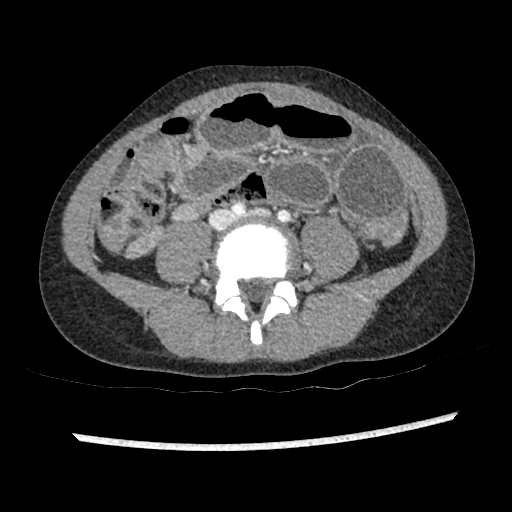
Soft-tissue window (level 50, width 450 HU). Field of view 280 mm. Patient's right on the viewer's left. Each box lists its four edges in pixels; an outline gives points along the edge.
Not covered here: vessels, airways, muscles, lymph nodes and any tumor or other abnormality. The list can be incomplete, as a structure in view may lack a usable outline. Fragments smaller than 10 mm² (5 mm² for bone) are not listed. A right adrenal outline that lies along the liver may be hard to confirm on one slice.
Axial CT image, 9 y, girl, contrast-enhanced.
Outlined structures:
[{"structure": "small intestine", "location": ["outline (258, 89) (264, 90) (274, 102) (293, 101) (344, 116) (355, 128) (354, 141) (357, 144) (384, 146) (403, 174) (403, 207) (387, 217) (370, 220) (350, 214) (334, 197) (318, 207) (295, 205) (277, 198) (266, 181) (265, 171) (281, 158) (298, 153) (282, 139) (259, 146) (252, 154) (256, 164) (214, 194) (209, 199) (211, 210) (191, 221) (171, 220) (166, 205) (141, 189) (106, 182) (123, 150) (150, 134) (166, 117) (184, 115) (196, 118) (218, 100)", "outline (153, 224) (159, 224) (163, 227) (163, 232) (157, 246) (152, 251) (141, 257) (124, 257) (123, 255) (126, 250) (146, 228)"], "area": "72.3 cm²"},
{"structure": "large intestine", "location": ["outline (108, 185) (128, 186) (151, 196) (164, 207) (163, 218) (145, 227) (118, 255) (111, 253) (102, 244) (96, 230) (98, 203)", "outline (252, 170) (257, 170) (263, 176) (266, 185) (273, 197) (273, 201) (263, 205) (254, 205) (242, 202) (236, 202) (223, 207) (216, 207) (213, 205) (212, 199) (214, 196) (239, 181)", "outline (405, 207) (409, 211) (409, 221) (407, 229) (403, 236) (390, 247) (386, 248) (376, 241) (364, 238) (355, 226) (355, 223) (358, 221) (371, 222) (384, 220) (396, 215)"], "area": "17.6 cm²"},
{"structure": "bones", "location": ["outline (245, 225) (274, 228) (286, 240) (287, 268) (281, 279) (293, 287) (296, 303) (287, 313) (278, 313) (266, 322) (262, 320) (264, 313) (279, 278) (252, 277) (240, 278) (237, 281) (239, 297) (244, 305) (244, 319) (233, 311) (224, 310) (216, 302) (216, 285) (220, 277) (216, 264) (218, 249) (229, 233)", "left=250, top=322, right=261, bottom=344"]},
{"structure": "skin surface", "location": ["outline (217, 65) (309, 66) (342, 76) (380, 102) (437, 158) (463, 203) (474, 251) (473, 280) (468, 297) (457, 317) (440, 335) (424, 346) (396, 357) (339, 363) (302, 374) (195, 377) (106, 363) (82, 352) (60, 333) (42, 299) (39, 260) (48, 216) (62, 185) (79, 162) (152, 93) (186, 72)"]}]